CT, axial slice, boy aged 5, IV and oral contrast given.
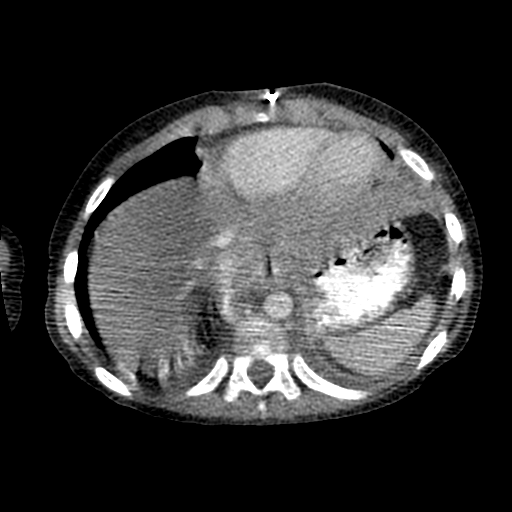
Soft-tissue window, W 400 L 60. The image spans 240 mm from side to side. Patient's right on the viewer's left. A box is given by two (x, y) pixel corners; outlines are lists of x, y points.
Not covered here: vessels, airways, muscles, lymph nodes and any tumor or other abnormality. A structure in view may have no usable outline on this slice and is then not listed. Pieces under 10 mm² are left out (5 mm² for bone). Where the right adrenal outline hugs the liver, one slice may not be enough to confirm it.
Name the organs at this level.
Right lung, liver, heart, spinal canal, esophagus, stomach and spleen.
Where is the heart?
Outline (284, 125) (363, 130) (380, 146) (385, 163) (372, 173) (323, 187) (291, 201) (248, 197) (226, 176) (221, 163) (224, 152) (230, 142) (242, 134); 20.9 cm².
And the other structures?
- Right lung: outline (183, 138) (192, 138) (195, 142) (193, 153) (198, 162) (195, 170) (161, 179) (128, 195) (106, 212) (94, 227) (83, 249) (84, 235) (88, 223) (113, 186) (136, 164) (172, 142); 6.5 cm²
- Liver: outline (402, 162) (430, 187) (433, 202) (429, 207) (382, 221) (311, 268) (295, 269) (270, 251) (258, 254) (241, 276) (227, 283) (207, 304) (191, 341) (169, 363) (155, 368) (134, 365) (117, 355) (100, 334) (88, 298) (90, 254) (107, 218) (138, 194) (182, 178) (198, 177) (216, 180) (255, 202) (285, 204) (302, 201) (327, 188) (363, 180); 72.0 cm²
- Spinal canal: (247, 359)-(274, 384)
- Esophagus: (260, 253)-(277, 279)
- Stomach: outline (390, 220) (397, 220) (407, 229) (413, 245) (415, 272) (408, 293) (392, 308) (359, 327) (335, 336) (319, 335) (310, 325) (304, 308) (304, 291) (310, 274) (328, 258); 19.0 cm²
- Spleen: outline (422, 293) (431, 293) (435, 301) (431, 323) (416, 345) (390, 369) (374, 375) (357, 373) (340, 365) (322, 345) (327, 340) (350, 336) (372, 328) (409, 305); 9.9 cm²
- Bones: (64, 251)-(77, 283); (64, 297)-(81, 338); (86, 178)-(112, 214); (96, 368)-(129, 395); outline (222, 357) (227, 364) (227, 369) (217, 384) (208, 392) (197, 395) (189, 395) (187, 393) (214, 368) (217, 361); outline (262, 344) (266, 345) (272, 354) (280, 353) (287, 356) (287, 371) (299, 391) (298, 395) (292, 399) (288, 399) (279, 390) (268, 390) (256, 394) (249, 390) (241, 389) (232, 400) (228, 401) (225, 397) (230, 388) (229, 383) (236, 358) (246, 356) (251, 358) (246, 368) (246, 375) (253, 385) (260, 391) (274, 376) (274, 366) (259, 352) (253, 353) (255, 349) (254, 346); outline (297, 355) (301, 357) (305, 364) (314, 373) (326, 381) (342, 388) (358, 391) (363, 395) (357, 399) (341, 399) (308, 386) (297, 375) (294, 369) (293, 363); outline (401, 150) (408, 150) (420, 157) (432, 174) (433, 176) (431, 179) (427, 180) (416, 172) (405, 161) (400, 153); (418, 332)-(446, 368); (445, 213)-(462, 243); (451, 268)-(465, 298)
- Skin surface: (1, 231)-(24, 308); outline (311, 83) (350, 88) (395, 108) (434, 140) (452, 166) (473, 212) (482, 257) (478, 310) (464, 346) (414, 391) (391, 404) (348, 417) (305, 423) (205, 425) (174, 421) (126, 407) (90, 386) (71, 369) (54, 345) (44, 315) (50, 237) (58, 214) (86, 165) (124, 127) (177, 100) (211, 91)